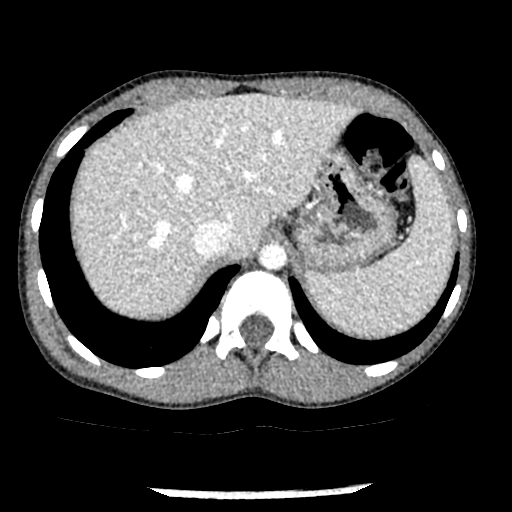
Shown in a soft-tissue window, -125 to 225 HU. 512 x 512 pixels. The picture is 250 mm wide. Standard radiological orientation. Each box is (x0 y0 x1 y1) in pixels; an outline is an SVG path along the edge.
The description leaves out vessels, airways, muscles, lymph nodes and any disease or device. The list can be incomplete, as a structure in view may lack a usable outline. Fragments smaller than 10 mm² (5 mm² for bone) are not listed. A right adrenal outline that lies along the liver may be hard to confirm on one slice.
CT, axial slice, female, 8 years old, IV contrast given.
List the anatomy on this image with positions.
| Organ or tissue | Where |
|---|---|
| Right lung | outline M118 111L127 113L81 149L83 154L73 174L67 200L71 251L95 301L118 318L139 324H161L181 314L217 272L229 266L237 269L225 284L195 344L182 355L160 365H119L87 347L58 312L40 252V224L52 175L87 133Z; 28.3 cm² |
| Liver | outline M238 94L345 104L355 106L357 111L340 128L337 140L329 146L306 196L268 221L260 244L252 255L227 257L225 254L235 240L233 227L224 219H205L194 228L192 242L207 263L191 296L179 309L156 319L132 317L113 310L90 285L73 240L71 198L85 152L101 139L166 104Z; 93.3 cm² |
| Spinal canal | outline M253 314H260L265 316L274 327L271 336L263 345L259 347H251L244 340L239 330V325L242 320L247 316Z |
| Left lung | outline M454 270L452 289L431 330L408 351L374 363H349L327 353L306 328L290 286L291 279H293L299 285L313 311L338 334L363 342H377L399 336L417 326L436 307L448 287Z; 8.8 cm² |
| Stomach | outline M334 145L339 146L352 162L358 180L390 206L395 233L390 243L371 259L340 269H323L309 265L301 254L297 244L296 219L302 208L310 210L321 200V172Z; 18.2 cm² |
| Spleen | outline M414 154L434 172L449 209L451 257L445 283L429 310L410 326L375 337L350 333L334 324L317 307L307 275L310 271L364 269L404 243L417 215L409 170V161Z; 28.1 cm² |
| Large intestine | outline M362 111L395 119L414 138L415 147L407 158L411 189L409 199H390L382 188H375L371 180H362L354 162L343 149L342 128Z; 10.9 cm² |
| Bones | (31 199 42 231); (37 269 52 307); (57 126 85 156); (68 336 99 365); (136 367 164 378); (201 316 219 342); outline M255 271L278 278L287 290L291 302L289 341L298 353V356L293 359L266 348L265 345L275 327L272 321L258 310L246 315L238 325L244 345L230 348L223 359L216 353L222 334L223 301L238 278Z; (294 323 317 353); (365 361 396 376); (432 150 444 169); (444 285 460 316); (457 209 466 231) |
| Skin surface | outline M162 70L226 74L343 72L388 86L419 113L449 152L463 183L475 226V259L469 292L461 311L437 345L411 371L366 397L330 407H295L266 399L243 398L199 408L166 409L80 387L62 377L46 362L24 320L18 290L19 230L26 195L50 145L79 112L118 86Z |